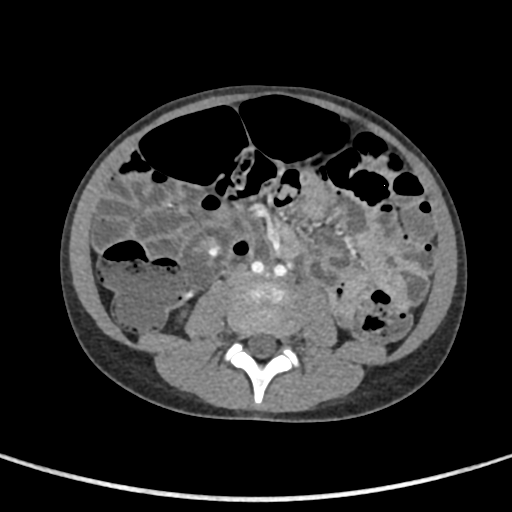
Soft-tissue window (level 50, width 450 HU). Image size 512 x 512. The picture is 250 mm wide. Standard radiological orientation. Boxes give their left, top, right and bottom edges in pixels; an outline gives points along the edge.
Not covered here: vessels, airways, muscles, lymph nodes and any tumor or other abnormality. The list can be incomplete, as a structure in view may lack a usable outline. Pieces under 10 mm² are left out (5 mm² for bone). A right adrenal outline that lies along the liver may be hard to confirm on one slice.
Axial CT image, 5-year-old female, with contrast.
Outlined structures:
| Organ or tissue | Where |
|---|---|
| Small intestine | outline (360, 130) (382, 137) (401, 155) (405, 165) (420, 178) (435, 214) (432, 242) (437, 260) (429, 274) (429, 290) (416, 306) (408, 309) (397, 307) (388, 290) (375, 286) (353, 305) (348, 325) (343, 328) (336, 321) (323, 287) (314, 279) (297, 273) (284, 260) (267, 263) (254, 259) (242, 271) (223, 273) (205, 288) (192, 290) (188, 287) (185, 268) (178, 259) (171, 255) (152, 255) (137, 237) (116, 239) (98, 252) (92, 246) (92, 217) (100, 191) (115, 167) (134, 149) (162, 176) (213, 194) (231, 206) (243, 207) (255, 214) (262, 221) (264, 231) (276, 250) (280, 239) (267, 195) (281, 173) (287, 168) (305, 170) (319, 166) (344, 150); 83.4 cm² |
| Large intestine | outline (124, 239) (138, 240) (151, 257) (172, 258) (183, 268) (186, 279) (183, 295) (170, 306) (165, 323) (157, 330) (136, 332) (120, 326) (111, 312) (114, 292) (98, 279) (96, 263) (99, 255) (109, 245); outline (265, 93) (286, 94) (342, 115) (353, 131) (350, 142) (310, 167) (297, 168) (279, 163) (279, 173) (273, 184) (261, 194) (241, 201) (230, 201) (202, 187) (160, 173) (147, 163) (138, 149) (139, 137) (165, 120) (215, 104) (235, 104); outline (376, 288) (387, 291) (391, 295) (392, 305) (395, 308) (408, 312) (412, 317) (408, 331) (395, 340) (386, 342) (364, 341) (355, 337) (350, 331) (349, 323) (355, 305); 55.6 cm² |
| Bones | outline (234, 344) (239, 344) (242, 348) (241, 350) (245, 352) (260, 369) (263, 369) (269, 362) (279, 355) (284, 355) (284, 350) (286, 349) (295, 355) (297, 364) (292, 364) (289, 369) (276, 373) (267, 383) (263, 391) (261, 401) (257, 403) (254, 399) (254, 386) (247, 372) (243, 368) (235, 366) (229, 359) (226, 358) (228, 350) |
| Skin surface | outline (229, 87) (271, 92) (315, 91) (359, 104) (386, 120) (411, 141) (445, 185) (457, 212) (465, 244) (467, 282) (463, 312) (451, 348) (440, 367) (422, 386) (396, 403) (357, 417) (319, 422) (189, 415) (151, 403) (114, 382) (91, 361) (78, 341) (62, 292) (60, 246) (66, 215) (82, 178) (112, 141) (150, 113) (188, 96) |